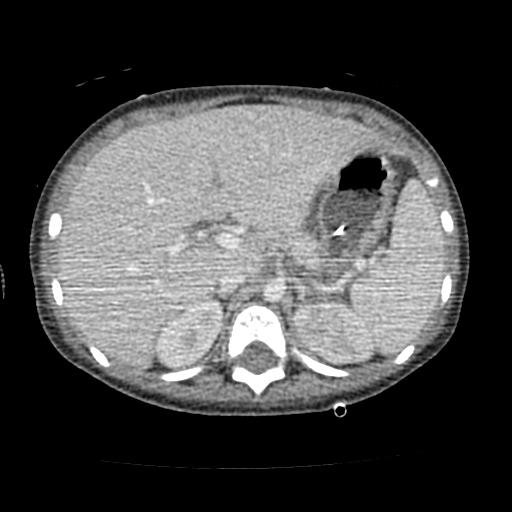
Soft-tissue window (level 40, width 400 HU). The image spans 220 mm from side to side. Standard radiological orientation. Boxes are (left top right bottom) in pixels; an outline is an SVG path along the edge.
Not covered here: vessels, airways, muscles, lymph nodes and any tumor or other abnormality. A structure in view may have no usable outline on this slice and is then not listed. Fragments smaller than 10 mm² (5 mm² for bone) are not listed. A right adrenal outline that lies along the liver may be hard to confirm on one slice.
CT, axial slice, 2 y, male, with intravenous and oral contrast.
On this slice:
| Organ or tissue | Where |
|---|---|
| Spinal canal | outline M254 341L264 342L269 346L273 354V363L265 371H250L246 369L240 361L241 354L245 346Z |
| Liver | outline M252 104L287 106L356 123L378 133L402 152H392L380 142L373 141L346 155L323 181L301 223L287 235L283 249L269 247L257 273L219 278L211 296L197 297L159 328L148 367L131 365L111 357L83 330L70 306L60 276L62 222L82 168L102 146L138 126Z |
| Spleen | outline M411 177L423 185L442 230L441 284L437 301L420 332L397 353L386 356L374 346L364 319L352 304L350 288L388 251L400 194Z |
| Stomach | outline M372 143H376L387 157L395 179L387 223L377 243L366 254L348 261L332 259L321 250L317 235V213L322 194L336 167L350 154Z |
| Pancreas | outline M298 230H305L311 234L317 243L320 265V269L317 271H311L298 265L292 259L289 253V236L291 233Z |
| Left adrenal gland | (292 277 304 300) |
| Right kidney | outline M202 297L215 299L221 307L222 318L214 341L199 359L186 367L177 368L164 365L154 350L158 333L166 324Z |
| Left kidney | outline M314 302H334L352 308L361 317L369 332L373 344L372 356L362 362L335 364L306 346L298 337L293 316L300 305Z |
| Bones | (49 214 61 237); (52 280 63 304); (90 347 108 366); (162 367 200 381); outline M249 307L268 309L276 316L284 340L285 355L282 358L265 342L259 339L252 340L235 356L230 355L228 345L235 320L240 313Z; outline M280 365L284 373L283 377L270 381L259 393H257L244 381H238L232 377V374L237 367H241L253 374L259 375L272 368H277Z; outline M295 349L300 354H303L326 366L346 372L347 374L342 376H334L320 373L308 366L303 361L302 358L294 351Z; (395 345 413 363); (440 211 453 231); (441 276 451 301) |
| Skin surface | outline M218 84L332 88L373 98L414 125L443 161L457 190L467 227L469 265L463 302L455 328L444 346L389 388L351 405L313 413L273 416L186 413L152 405L117 391L68 361L48 338L35 302L29 240L38 199L56 163L88 126L126 101L162 90Z |